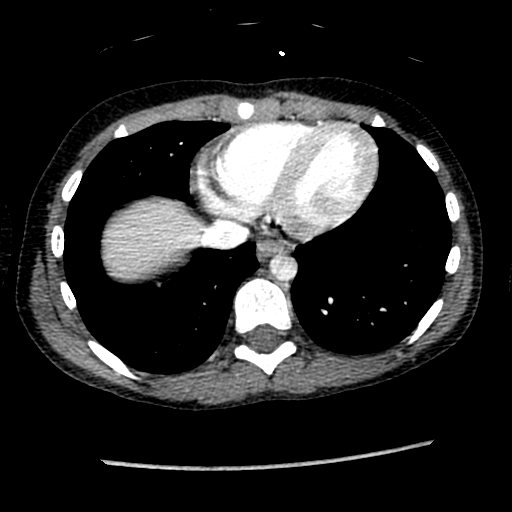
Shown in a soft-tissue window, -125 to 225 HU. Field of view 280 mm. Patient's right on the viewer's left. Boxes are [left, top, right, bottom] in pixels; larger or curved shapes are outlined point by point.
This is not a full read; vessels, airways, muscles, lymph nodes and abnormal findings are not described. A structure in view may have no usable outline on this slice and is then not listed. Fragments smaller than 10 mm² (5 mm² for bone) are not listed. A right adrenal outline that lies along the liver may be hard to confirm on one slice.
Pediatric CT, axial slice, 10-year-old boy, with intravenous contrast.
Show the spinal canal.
At [249, 326, 278, 354].
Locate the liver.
Outline 146,197 178,201 198,213 207,225 196,246 169,272 156,279 122,283 113,279 103,266 101,237 109,219 120,206; 20.5 cm².
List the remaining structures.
- Right lung: outline 163,122 216,122 226,128 203,143 191,157 187,165 186,199 161,193 139,193 123,197 110,209 98,235 98,258 105,277 118,286 155,292 205,250 236,250 249,243 254,245 257,261 256,269 233,292 227,320 214,349 193,367 171,373 139,369 96,338 80,313 64,265 68,208 90,164 114,140; 71.2 cm²
- Left lung: outline 369,127 394,132 416,151 431,171 443,194 451,239 439,291 414,327 401,339 382,349 343,353 320,345 300,322 292,301 292,284 299,267 295,252 298,247 319,239 349,220 376,185 380,172 380,148 367,129; 65.4 cm²
- Heart: outline 330,120 351,122 363,128 374,140 378,152 378,171 372,188 358,208 335,227 317,237 300,241 272,223 228,220 205,208 195,189 194,169 200,150 212,138 243,124; 51.7 cm²
- Esophagus: [257, 240, 279, 256]
- Bones: [51, 226, 63, 256]; [61, 282, 75, 308]; [62, 171, 80, 200]; outline 90,341 95,342 119,359 131,375 126,376 119,373 103,361 95,354 90,347; [115, 125, 127, 136]; [235, 278, 289, 331]; outline 285,342 291,342 295,347 295,350 281,360 270,373 265,372 253,362 237,357 235,354 235,350 243,345 257,354 268,355 275,351; [238, 103, 252, 118]; [372, 116, 383, 125]; outline 438,300 441,300 442,303 437,315 416,339 410,341 411,337 418,328 420,321 434,303; [417, 145, 438, 170]; [446, 193, 459, 220]; [446, 246, 460, 272]
- Skin surface: outline 314,76 365,82 401,97 435,126 459,161 479,213 483,275 477,308 457,342 423,365 368,387 314,399 266,401 214,410 173,409 125,399 86,385 49,361 22,324 11,278 1,274 1,225 15,228 20,223 38,180 74,123 93,106 111,96 161,82 191,79 262,82